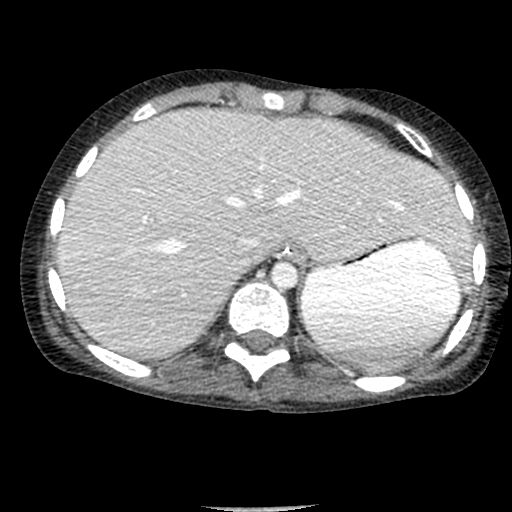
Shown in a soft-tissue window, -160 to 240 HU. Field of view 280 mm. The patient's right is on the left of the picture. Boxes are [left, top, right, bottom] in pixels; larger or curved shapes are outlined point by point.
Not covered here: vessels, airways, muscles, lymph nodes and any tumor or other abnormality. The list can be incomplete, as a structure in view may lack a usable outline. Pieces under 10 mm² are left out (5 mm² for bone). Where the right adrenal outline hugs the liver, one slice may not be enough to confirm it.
Axial CT, 12-year-old boy, with intravenous and oral contrast.
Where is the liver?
Outline 194,106 260,115 301,113 330,116 380,134 396,151 429,166 449,184 468,237 472,284 463,290 456,266 448,253 425,235 393,239 342,262 322,261 290,243 282,243 238,279 212,325 189,346 158,359 129,358 112,352 79,324 68,304 58,253 64,214 87,172 117,138 154,116.
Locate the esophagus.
At [283, 247, 290, 255].
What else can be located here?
- Spinal canal: outline 258,329 267,332 269,336 269,342 263,349 253,350 248,347 246,343 246,337 251,331
- Spleen: [363, 363, 405, 372]
- Stomach: outline 416,239 428,241 446,254 461,291 457,311 442,336 421,351 384,356 335,355 319,347 306,330 300,311 302,287 311,269 317,264 325,267 345,264 383,246
- Bones: outline 50,270 55,271 62,284 62,289 65,298 63,309 58,305 55,300 50,287 48,276; outline 58,199 62,200 64,203 64,213 60,229 53,234 50,230 50,222 54,205; [76, 147, 97, 176]; outline 91,345 98,346 118,356 132,360 145,367 149,371 149,373 145,376 132,376 118,371 98,358 89,348 89,346; [134, 104, 155, 120]; outline 231,343 234,343 245,350 250,356 266,356 269,353 276,350 285,350 288,353 289,357 285,361 278,362 272,365 266,369 256,380 254,380 249,370 244,365 226,354 225,349; outline 254,283 258,286 266,284 269,290 273,289 278,292 285,301 288,316 287,327 279,336 275,336 265,329 258,327 240,333 230,323 230,306 235,294 247,284; [263, 93, 283, 109]; outline 387,376 400,377 403,379 403,382 391,389 378,392 364,389 356,384 358,380 365,377; outline 398,124 404,124 408,126 418,135 427,144 431,154 428,156 417,149 400,131 398,128; outline 467,310 471,310 472,315 470,323 465,333 449,351 444,353 443,351 447,345 450,334 460,318; outline 457,185 459,185 462,188 472,207 473,215 470,219 464,215 459,206 459,203 455,195 455,188; outline 478,244 482,246 485,255 485,270 483,278 480,283 477,283 475,280 472,265 473,252
- Skin surface: outline 200,68 237,70 313,86 370,88 395,93 435,112 470,144 491,179 510,226 511,241 510,298 489,359 470,385 446,395 338,411 246,411 143,395 64,371 42,354 32,338 24,314 20,254 32,204 52,162 76,128 112,97 156,76